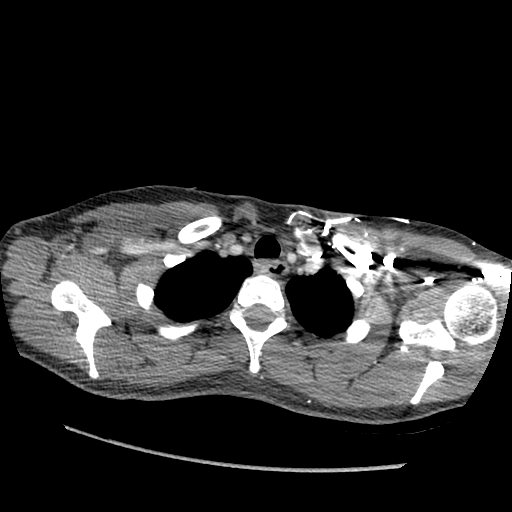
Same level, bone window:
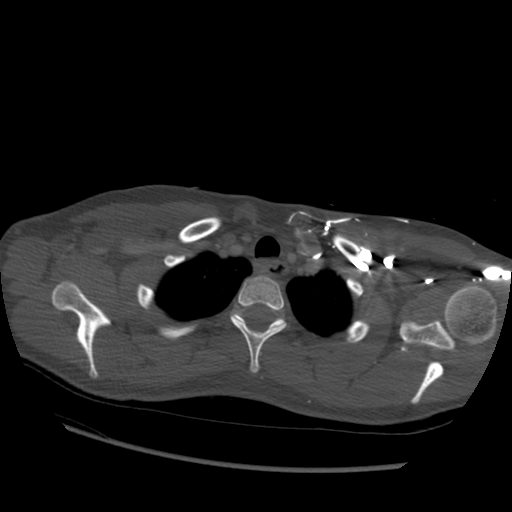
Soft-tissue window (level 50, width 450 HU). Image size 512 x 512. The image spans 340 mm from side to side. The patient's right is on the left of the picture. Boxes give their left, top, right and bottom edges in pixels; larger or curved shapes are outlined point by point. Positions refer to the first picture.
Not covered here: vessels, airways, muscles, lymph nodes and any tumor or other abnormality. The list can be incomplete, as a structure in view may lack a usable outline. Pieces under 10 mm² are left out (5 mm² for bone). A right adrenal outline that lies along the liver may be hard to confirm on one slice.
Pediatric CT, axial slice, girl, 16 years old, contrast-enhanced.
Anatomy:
- Right lung: outline (204, 250) (212, 251) (222, 258) (243, 256) (251, 264) (251, 273) (242, 281) (230, 303) (219, 313) (190, 321) (176, 321) (156, 305) (156, 286) (166, 271); area 21.3 cm²
- Vertebral canal: outline (257, 303) (267, 306) (271, 311) (271, 320) (269, 324) (261, 329) (251, 327) (244, 318) (244, 312) (246, 308)
- Esophagus: outline (273, 260) (283, 260) (287, 263) (288, 270) (283, 276) (274, 277) (261, 272) (261, 266) (264, 263); area 1.8 cm²
- Left lung: outline (326, 268) (332, 270) (345, 283) (351, 297) (351, 317) (344, 329) (323, 337) (308, 330) (296, 318) (286, 287) (297, 276) (314, 276); area 14.5 cm²
- Bone: outline (63, 281) (73, 282) (110, 320) (109, 325) (98, 328) (94, 335) (92, 347) (94, 365) (98, 373) (96, 377) (90, 375) (87, 356) (75, 338) (79, 324) (77, 315) (70, 310) (57, 309) (51, 301) (52, 290) (57, 284); outline (140, 283) (149, 286) (153, 291) (151, 301) (147, 309) (142, 307) (137, 301) (136, 291) (138, 284); outline (192, 325) (194, 327) (191, 331) (175, 339) (165, 337) (160, 332) (161, 327) (183, 327); outline (182, 253) (189, 255) (186, 255) (182, 261) (175, 265) (168, 267) (163, 261) (167, 254) (179, 255); outline (210, 216) (215, 216) (220, 220) (220, 226) (215, 231) (194, 242) (183, 243) (180, 241) (178, 234) (182, 228) (189, 223); outline (237, 309) (242, 310) (241, 313) (245, 321) (245, 324) (251, 330) (254, 331) (265, 331) (276, 318) (282, 315) (286, 323) (286, 326) (283, 329) (270, 336) (262, 344) (260, 354) (258, 356) (259, 368) (256, 372) (250, 370) (250, 354) (247, 342) (242, 332) (233, 324) (230, 319) (231, 312); outline (259, 275) (265, 275) (279, 285) (279, 290) (281, 292) (281, 296) (284, 302) (281, 311) (274, 312) (265, 304) (258, 302) (245, 308) (238, 302) (238, 295) (244, 282) (247, 279); outline (335, 235) (345, 238) (364, 251) (368, 259) (368, 262) (362, 270) (359, 270) (337, 248) (332, 247) (332, 239); outline (347, 276) (355, 278) (361, 284) (364, 289) (361, 295) (356, 296) (348, 287) (346, 283); outline (358, 319) (366, 321) (369, 325) (369, 329) (365, 336) (359, 341) (355, 343) (348, 342) (346, 339) (348, 334) (347, 330) (353, 322); outline (471, 282) (478, 283) (495, 300) (496, 326) (490, 338) (480, 343) (470, 344) (453, 335) (451, 337) (455, 342) (456, 351) (435, 350) (431, 346) (415, 343) (406, 343) (406, 352) (400, 350) (404, 341) (399, 329) (405, 320) (426, 324) (439, 319) (448, 332) (443, 314) (445, 303) (449, 296); outline (431, 361) (440, 362) (443, 367) (443, 373) (440, 378) (438, 378) (426, 388) (426, 390) (422, 394) (417, 403) (412, 403) (410, 400) (417, 391) (419, 384) (425, 373) (426, 367)
- Body surface (skin): outline (153, 185) (196, 188) (279, 204) (427, 222) (458, 232) (509, 257) (510, 298) (495, 345) (474, 388) (461, 404) (446, 411) (414, 421) (371, 426) (312, 417) (264, 401) (233, 395) (197, 394) (164, 401) (109, 399) (82, 391) (27, 359) (18, 348) (1, 296) (1, 235) (18, 222) (99, 194)